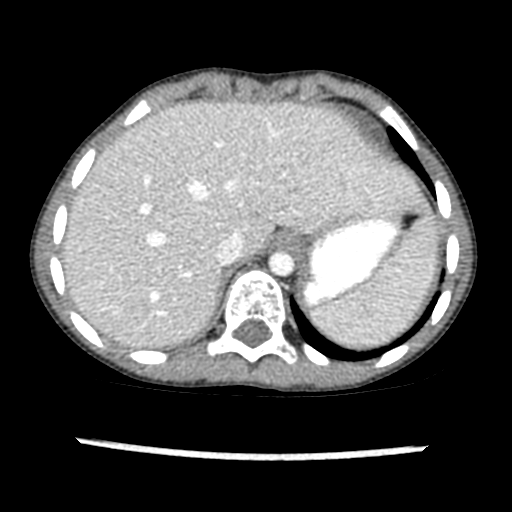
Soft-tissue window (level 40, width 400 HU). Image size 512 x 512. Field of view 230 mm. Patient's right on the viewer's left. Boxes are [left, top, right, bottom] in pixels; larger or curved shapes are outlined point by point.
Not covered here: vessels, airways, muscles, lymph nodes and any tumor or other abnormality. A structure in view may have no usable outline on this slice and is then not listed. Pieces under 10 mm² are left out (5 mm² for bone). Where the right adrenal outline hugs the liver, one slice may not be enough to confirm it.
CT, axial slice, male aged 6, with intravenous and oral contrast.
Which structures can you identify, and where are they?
Spinal canal: [237, 321, 268, 345]
Left lung: outline 293,301 311,325 329,341 348,350 357,352 368,352 376,350 377,353 363,359 342,360 329,357 320,352 310,345 300,333 292,312; outline 390,129 393,129 412,150 426,173 431,188 429,188 416,172 401,158 388,135 388,131; outline 434,299 434,303 421,325 408,337 402,341 398,341 415,325
Heart: outline 344,105 353,106 363,110 380,125 385,134 388,150 385,151 375,147 367,142 356,132 344,117 341,111
Esophagus: [274, 230, 302, 250]
Liver: outline 200,101 279,102 330,110 367,146 407,171 427,199 432,213 362,213 336,220 311,232 278,225 261,248 221,269 213,313 199,332 178,343 159,347 132,347 113,341 82,316 66,286 63,243 72,205 97,160 123,132 161,110
Spleen: outline 426,215 431,216 437,226 438,260 429,292 412,320 394,338 366,349 346,347 326,336 312,320 310,311 368,285 414,222
Stomach: outline 379,214 392,214 400,223 397,243 380,266 359,287 319,305 306,306 302,301 301,287 309,240 319,231 338,222
Bones: [50, 257, 64, 293]; [53, 205, 67, 243]; [71, 149, 95, 187]; [71, 312, 102, 347]; [124, 100, 150, 124]; [130, 350, 166, 364]; outline 253,270 269,276 279,287 284,311 281,333 296,354 292,363 288,363 276,353 265,353 250,361 236,351 213,355 208,351 208,345 218,340 226,330 226,304 232,286 239,277 with a hole 252,315 262,319 272,332 272,336 267,341 255,348 250,348 231,336 232,330; [304, 345, 328, 365]; [376, 345, 408, 367]; outline 387,106 389,106 405,124 413,136 417,148 413,148 399,132 381,116 380,113; [432, 291, 450, 324]; [435, 181, 450, 217]; [446, 235, 459, 272]
Skin surface: outline 200,68 257,72 327,70 352,76 390,97 439,153 453,175 471,217 476,268 469,293 451,324 412,362 367,385 322,394 248,387 172,387 139,381 111,369 73,342 52,318 35,287 29,254 38,214 54,181 82,141 131,96 162,78